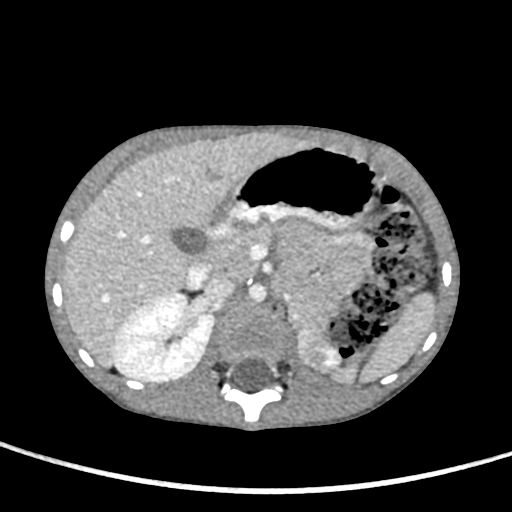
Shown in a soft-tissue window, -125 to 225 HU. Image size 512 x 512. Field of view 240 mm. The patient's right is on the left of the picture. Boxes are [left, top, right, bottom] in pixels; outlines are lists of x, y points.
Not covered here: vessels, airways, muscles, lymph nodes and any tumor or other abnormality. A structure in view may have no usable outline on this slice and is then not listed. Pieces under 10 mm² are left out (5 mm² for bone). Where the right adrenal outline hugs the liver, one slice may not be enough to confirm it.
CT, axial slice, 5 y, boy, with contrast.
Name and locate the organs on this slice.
The spinal canal is at [230, 358, 274, 392]. The liver is at outline 252,132 294,136 309,140 311,144 271,157 253,168 230,189 202,225 178,224 169,229 168,237 175,249 191,258 185,269 185,283 176,291 139,303 125,316 107,347 110,366 103,368 75,335 63,304 64,261 81,216 118,173 148,154 183,142. Gallbladder at [169, 225, 210, 256]. Spleen: outline 424,292 433,295 436,303 435,313 425,337 404,364 368,382 361,383 357,380 353,384 345,385 331,378 330,375 342,365 354,368 359,366 357,372 359,376 382,339 411,301. Stomach at outline 311,146 327,146 354,153 376,168 381,181 380,194 372,215 365,222 354,227 331,229 298,216 275,222 263,219 244,224 225,215 221,208 224,199 246,175 272,158. The pancreas is at outline 264,222 273,225 275,236 270,242 254,243 249,247 249,255 251,259 257,263 259,267 258,272 253,277 240,284 236,284 221,275 213,276 212,274 217,264 229,247 251,225. Duodenum at outline 218,207 224,216 231,222 246,225 248,227 222,254 203,288 200,290 187,289 185,288 187,282 187,268 194,259 203,256 210,249 211,238 208,231 203,226. Small intestine: outline 291,217 333,231 361,228 369,234 374,245 361,281 339,312 324,326 324,334 341,362 329,375 300,362 288,307 268,288 277,256 276,224. Large intestine at outline 385,184 396,187 421,220 433,269 432,283 409,302 372,352 357,365 349,366 341,361 325,330 328,323 341,313 368,271 375,250 368,224. The right kidney is at outline 169,293 183,295 186,302 177,327 165,339 167,345 186,334 201,314 214,316 200,360 188,373 169,382 147,383 126,377 110,360 112,338 135,308. Bones at [53, 284, 62, 305]; [60, 221, 73, 241]; [79, 349, 93, 366]; [127, 380, 142, 389]; outline 226,384 229,386 230,389 236,389 248,395 255,394 264,389 275,389 276,387 279,387 281,389 278,392 280,398 278,400 266,403 260,410 259,415 255,421 247,421 245,419 245,414 242,407 237,402 227,400 224,397 225,394 222,393 222,389; [382, 374, 396, 383]; [423, 332, 436, 350]; [442, 263, 451, 285]. The skin surface is at outline 197,124 293,124 355,134 399,152 428,183 443,208 457,248 457,304 449,331 436,355 411,383 388,401 368,413 340,423 238,433 155,419 126,410 92,385 69,359 52,327 44,290 47,249 62,207 84,174 120,143 157,128.